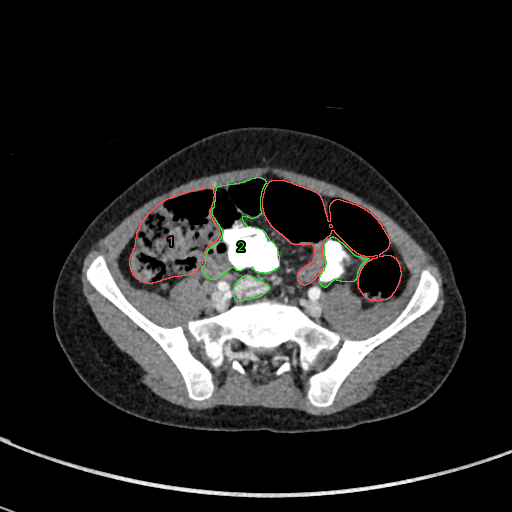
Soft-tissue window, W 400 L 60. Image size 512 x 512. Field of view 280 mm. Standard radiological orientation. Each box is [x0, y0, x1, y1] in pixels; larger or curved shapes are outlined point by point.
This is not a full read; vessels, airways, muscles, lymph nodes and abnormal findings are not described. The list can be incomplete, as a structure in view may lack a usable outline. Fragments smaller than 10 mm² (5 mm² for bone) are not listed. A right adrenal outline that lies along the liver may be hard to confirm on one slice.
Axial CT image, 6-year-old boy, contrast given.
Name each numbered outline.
1: large intestine
2: small intestine
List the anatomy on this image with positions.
- Large intestine: outline 205,187 213,189 209,212 220,235 205,250 201,265 187,275 152,283 137,279 130,269 129,258 143,219 163,200; outline 271,180 284,180 317,192 329,221 329,205 335,199 356,204 370,212 390,242 379,255 393,256 400,266 400,280 392,295 387,299 370,300 362,294 357,283 360,270 377,256 356,253 333,230 322,244 324,263 319,274 311,282 301,284 297,280 298,272 312,261 314,247 290,243 266,219 262,197
- Small intestine: outline 255,177 266,181 260,197 261,213 254,218 243,216 242,219 248,226 262,229 275,244 279,266 266,273 250,267 241,270 231,267 219,277 210,279 201,267 208,248 222,235 212,215 216,187; [233, 274, 269, 301]; outline 332,236 342,242 355,255 368,259 360,266 357,277 354,281 340,281 335,279 326,287 324,287 319,282 319,276 326,263 324,256 324,243
- Skeleton: outline 99,256 103,258 113,281 124,298 138,312 157,326 168,329 180,327 182,329 190,354 211,376 213,388 208,397 199,400 192,398 181,372 163,348 90,282 87,271; outline 263,302 297,308 312,322 337,335 337,343 330,349 321,349 311,362 305,359 307,367 304,368 301,348 295,340 288,339 271,347 255,347 232,337 222,343 222,359 215,365 207,354 204,340 198,340 188,324 219,315 235,306; [232, 361, 243, 373]; [277, 362, 289, 374]; outline 425,270 438,285 438,294 433,304 371,349 341,382 329,405 317,406 313,404 308,396 311,386 310,379 325,371 336,360 346,340 366,340 391,325 407,307
- Outer skin contour: outline 252,126 315,134 351,149 397,189 443,247 465,309 465,338 448,377 416,408 382,421 331,432 292,434 180,429 145,421 110,405 81,380 66,358 54,329 54,290 68,254 89,224 132,183 174,152 211,134